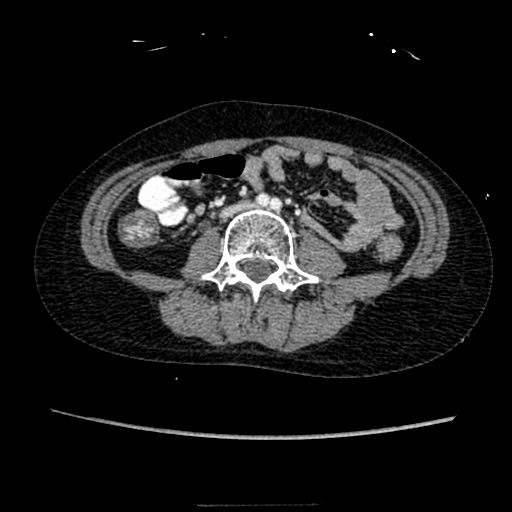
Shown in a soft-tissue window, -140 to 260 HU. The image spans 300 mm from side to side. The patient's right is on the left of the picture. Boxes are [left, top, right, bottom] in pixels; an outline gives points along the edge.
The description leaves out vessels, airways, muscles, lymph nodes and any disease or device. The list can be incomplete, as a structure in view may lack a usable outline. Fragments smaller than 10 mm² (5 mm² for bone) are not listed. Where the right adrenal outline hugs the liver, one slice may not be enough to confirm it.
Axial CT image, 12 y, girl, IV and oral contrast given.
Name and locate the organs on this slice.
| Label | Position |
|---|---|
| Large intestine | [118, 209, 159, 247]; [376, 233, 403, 261] |
| Small intestine | outline 276,144 347,158 357,168 370,169 388,187 395,211 403,217 403,225 384,227 359,251 342,251 334,247 303,224 300,214 307,211 340,240 356,219 341,204 331,206 323,199 310,199 307,195 326,188 340,199 354,202 356,187 343,178 340,169 330,168 326,158 312,166 306,163 302,154 294,159 280,158 285,175 282,181 274,181 264,163 261,176 265,188 258,192 244,179 226,179 209,174 200,178 200,195 190,187 177,186 175,189 187,210 175,225 162,225 153,211 138,202 141,186 178,162 236,152 259,157 |
| Bones | outline 252,210 270,212 285,223 292,235 291,246 296,265 303,272 315,276 315,282 301,283 293,289 284,290 273,283 264,283 278,269 278,265 272,259 255,255 241,258 235,265 250,280 261,285 256,298 247,283 227,282 220,288 215,281 203,277 217,268 230,223 237,216 |
| Skin surface | outline 222,100 295,104 353,116 392,132 443,170 473,203 491,247 491,289 471,332 450,351 424,365 365,379 325,379 233,364 186,365 144,361 97,349 67,333 46,310 34,277 36,241 52,205 87,166 125,138 185,110 |